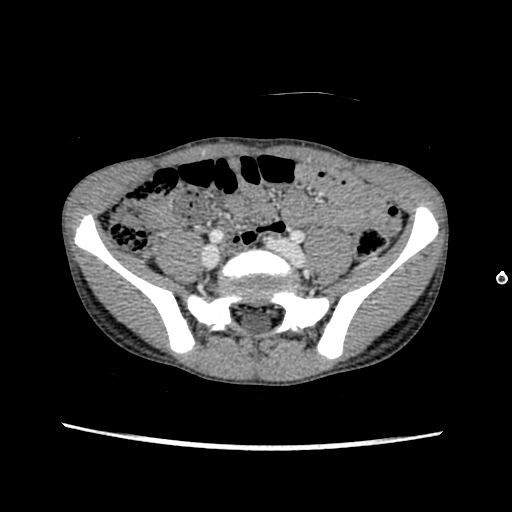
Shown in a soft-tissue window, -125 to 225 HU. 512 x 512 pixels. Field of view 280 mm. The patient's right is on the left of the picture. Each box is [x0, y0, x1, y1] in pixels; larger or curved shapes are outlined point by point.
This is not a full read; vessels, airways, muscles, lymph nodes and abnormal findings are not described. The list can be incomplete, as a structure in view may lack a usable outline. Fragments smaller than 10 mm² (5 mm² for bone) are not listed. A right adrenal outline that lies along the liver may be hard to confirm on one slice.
Axial CT, boy, 7 years old, IV contrast given.
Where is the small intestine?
Outline 240,153 281,155 358,176 383,190 398,205 405,217 401,229 393,237 374,223 350,232 332,225 298,228 223,256 220,241 225,232 215,223 157,229 127,217 112,218 104,226 98,219 113,200 155,170 183,161.
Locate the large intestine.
At [109, 220, 158, 256]; [353, 226, 389, 260].
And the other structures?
- Skeleton: outline 88,215 92,217 97,234 104,247 119,264 137,277 171,292 194,341 191,349 185,352 173,350 163,320 152,301 138,287 103,260 75,242 76,230 81,221; [187, 296, 235, 329]; [223, 250, 289, 276]; [273, 293, 328, 330]; outline 419,207 428,210 435,220 438,231 433,239 398,266 363,299 348,324 342,352 337,357 329,358 319,352 318,344 341,297 376,279 399,257 411,235 416,210
- Outer skin contour: outline 212,137 292,138 317,142 353,156 405,166 437,189 445,204 448,220 443,278 427,318 402,348 372,365 306,383 235,385 210,381 135,355 98,327 78,295 68,265 62,235 62,211 66,198 84,177 100,168